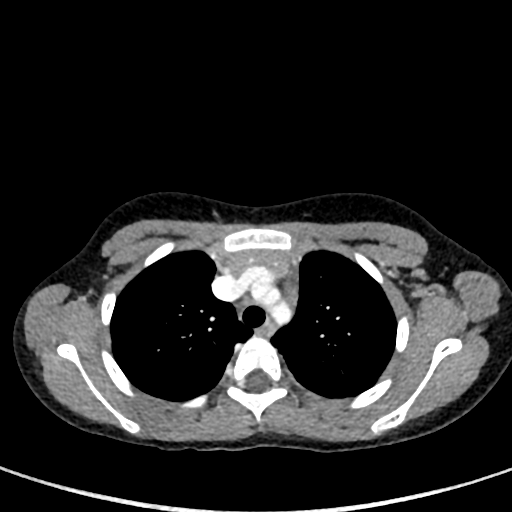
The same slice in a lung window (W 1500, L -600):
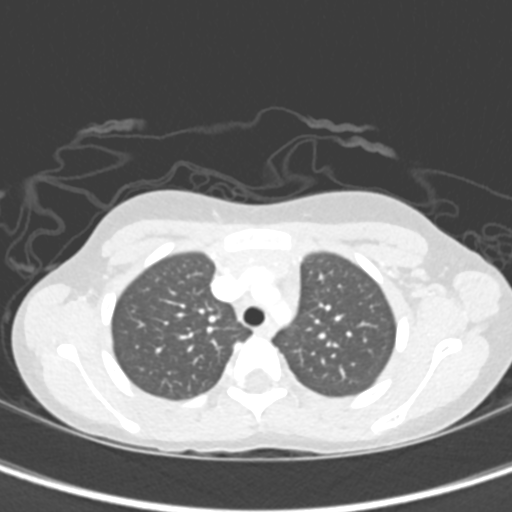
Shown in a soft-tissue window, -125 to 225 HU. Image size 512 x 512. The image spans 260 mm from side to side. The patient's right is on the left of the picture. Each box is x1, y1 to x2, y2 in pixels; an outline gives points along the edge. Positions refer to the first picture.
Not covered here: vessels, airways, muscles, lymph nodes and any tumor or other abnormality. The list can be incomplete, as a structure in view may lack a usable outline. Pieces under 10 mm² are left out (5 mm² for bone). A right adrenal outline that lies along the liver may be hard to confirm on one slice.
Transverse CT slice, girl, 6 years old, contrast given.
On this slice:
- Spinal canal: x1=243 y1=369 x2=270 y2=392
- Right lung: outline [183, 252, 201, 252, 210, 259, 215, 266, 209, 284, 211, 293, 218, 300, 230, 304, 240, 322, 245, 310, 251, 306, 261, 311, 261, 322, 251, 329, 251, 334, 244, 341, 233, 345, 220, 378, 210, 389, 188, 399, 172, 400, 152, 395, 128, 378, 114, 355, 111, 323, 119, 296, 139, 274, 163, 258]; 37.6 cm²
- Left lung: outline [318, 252, 335, 254, 359, 267, 381, 289, 395, 322, 395, 341, 387, 362, 366, 389, 353, 395, 323, 395, 301, 383, 272, 340, 295, 318, 300, 301, 300, 266, 308, 255]; 31.1 cm²
- Thymus: outline [248, 249, 277, 250, 285, 254, 293, 268, 297, 281, 295, 298, 289, 297, 286, 294, 282, 279, 265, 265, 251, 265, 243, 269, 236, 276, 230, 271, 227, 262, 230, 255, 237, 251]; 4.0 cm²
- Esophagus: x1=256 y1=321 x2=275 y2=337
- Bones: outline [62, 344, 71, 344, 75, 348, 80, 365, 92, 385, 113, 409, 138, 426, 139, 428, 137, 431, 132, 432, 126, 429, 116, 416, 91, 390, 78, 366, 73, 361, 62, 357, 57, 352, 57, 348]; x1=101 y1=294 x2=115 y2=324; outline [103, 352, 106, 352, 110, 355, 124, 375, 128, 382, 131, 395, 122, 391, 110, 377, 103, 361]; x1=145 y1=243 x2=173 y2=265; x1=186 y1=397 x2=204 y2=406; x1=224 y1=229 x2=290 y2=251; outline [231, 387, 237, 388, 246, 394, 262, 394, 277, 388, 284, 389, 286, 393, 282, 397, 274, 400, 267, 405, 260, 413, 259, 419, 257, 419, 255, 414, 248, 407, 228, 394, 228, 390]; x1=234 y1=337 x2=280 y2=380; outline [386, 380, 390, 381, 389, 386, 377, 399, 362, 407, 352, 406, 354, 401, 362, 393]; x1=356 y1=254 x2=382 y2=282; outline [449, 338, 458, 339, 461, 342, 461, 347, 456, 352, 446, 355, 439, 361, 432, 374, 407, 409, 404, 418, 398, 424, 391, 427, 379, 429, 375, 432, 372, 429, 373, 424, 380, 418, 396, 410, 405, 403, 416, 391, 430, 368, 433, 353, 436, 346, 441, 341]; x1=396 y1=318 x2=408 y2=351
- Skin surface: outline [155, 192, 185, 192, 254, 206, 340, 192, 370, 193, 400, 202, 510, 282, 510, 369, 473, 408, 446, 427, 418, 441, 374, 451, 334, 454, 275, 447, 236, 451, 163, 451, 78, 429, 44, 406, 26, 383, 14, 352, 16, 317, 36, 285, 72, 257, 112, 211, 134, 198]